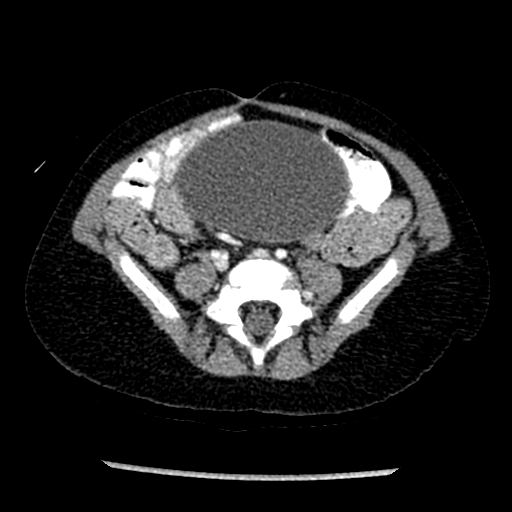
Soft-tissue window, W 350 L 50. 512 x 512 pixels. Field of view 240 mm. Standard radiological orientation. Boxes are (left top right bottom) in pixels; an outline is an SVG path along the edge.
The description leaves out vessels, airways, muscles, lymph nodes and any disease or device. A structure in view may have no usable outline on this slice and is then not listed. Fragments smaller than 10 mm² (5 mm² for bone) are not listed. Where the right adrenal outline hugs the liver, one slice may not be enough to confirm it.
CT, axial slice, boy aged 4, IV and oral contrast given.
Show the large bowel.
Outline M117 198L134 201L154 230L171 238L179 256V264L175 268L161 270L152 266L140 252L127 244L110 227L107 210L111 202Z; outline M163 184L173 186L177 199L193 219L197 227V235L194 238L170 231L166 229L159 221L155 211V204L158 190Z; outline M247 105H255L283 114L305 118L321 126L323 128V135H319L294 123L281 120L263 119L254 121H243L237 110Z; outline M392 197L409 200L413 210L409 222L396 234L394 243L387 253L378 254L361 265L350 267L328 261L319 252L302 245L304 239L332 228L339 220L350 216L356 206L374 214L385 200Z; area 20.6 cm².
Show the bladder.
Outline M259 122H275L304 130L328 145L341 161L347 177L345 202L337 216L325 226L290 241L262 240L209 225L182 201L177 189V173L190 151L216 132Z; area 35.0 cm².
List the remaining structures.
Small bowel: outline M228 114H235L239 119L221 126L199 139L181 158L172 178L157 186L149 207L133 196H110L115 184L128 166L145 150L174 134Z; outline M328 128L338 130L366 146L385 170L390 189L379 200L375 209L372 210L360 202L343 216L350 199L351 176L348 166L342 157L325 139Z; area 13.5 cm²
Bone: outline M125 255L169 301L177 313L176 317H169L164 315L155 305L154 302L125 273L121 265V257Z; outline M251 260L273 262L287 271L288 277L280 288L297 290L300 303L311 311L310 317L290 326L292 332L289 336L267 349L282 315L280 306L274 301L250 299L238 306L241 329L249 345L242 343L228 332L230 324L218 321L207 312L219 298L222 289L227 285L233 286L229 280L233 270Z; (252 347 264 364); outline M391 259L395 261L397 272L368 300L352 318L347 322H344L339 316L340 312L349 301L364 288Z
Body surface (skin): outline M285 81L320 86L366 102L401 126L445 171L473 219L487 257L489 304L478 331L397 395L365 409L328 416L227 415L175 409L110 391L65 369L45 349L30 324L25 304V283L42 232L87 156L124 120L168 97L201 88L251 94Z